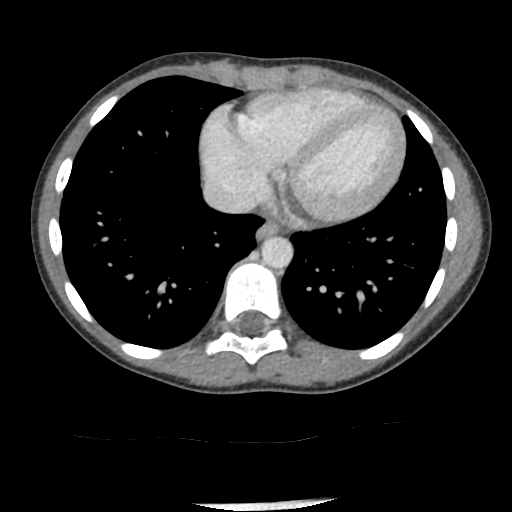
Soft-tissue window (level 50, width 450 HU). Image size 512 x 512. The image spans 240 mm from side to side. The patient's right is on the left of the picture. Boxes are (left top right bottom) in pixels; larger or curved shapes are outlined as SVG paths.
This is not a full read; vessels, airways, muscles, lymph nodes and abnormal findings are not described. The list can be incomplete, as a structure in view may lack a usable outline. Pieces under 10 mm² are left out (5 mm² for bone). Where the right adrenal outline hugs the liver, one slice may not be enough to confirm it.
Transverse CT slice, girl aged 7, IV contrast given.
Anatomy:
[{"structure": "spinal canal", "location": ["outline M247 310H256L263 315L265 322L264 327L262 331L256 335H247L240 331L237 327L238 317L241 313Z"]},
{"structure": "right lung", "location": ["outline M169 76H184L239 91L235 97L218 103L201 122L197 135L199 189L201 199L212 210L222 214H250L260 218L262 223L253 233L254 247L227 270L215 306L199 330L186 341L171 347H151L127 341L110 332L84 302L66 269L60 209L76 155L94 127L135 88Z with a hole M130 271L136 275L128 282L124 278L106 277Z with a hole M168 275L178 286L175 290L168 286L162 297V306L157 310L155 288Z"]},
{"structure": "left lung", "location": ["outline M405 118L427 143L441 175L445 229L437 268L417 308L390 335L366 347H339L325 343L300 326L282 294V279L296 254L291 238L297 232L311 233L347 224L369 214L383 202L400 179L406 162L408 139Z with a hole M387 257L415 267L411 270L399 264H387L384 261Z with a hole M367 279L376 282V294L365 284Z with a hole M357 287L366 295L361 317L357 315Z"]},
{"structure": "heart", "location": ["outline M321 84H338L367 91L381 98L398 114L405 137L404 158L395 183L381 201L355 218L309 230L294 229L256 213H228L211 207L202 195L199 165L200 132L209 114L219 105L251 92Z"]},
{"structure": "esophagus", "location": ["(256 221 286 241)"]},
{"structure": "bones", "location": ["(48 219 61 254)", "(55 158 71 191)", "(65 282 91 320)", "(90 96 116 124)", "(122 344 160 359)", "outline M275 329L279 330L280 335L285 341V348L265 353L253 363L248 362L241 354L234 351L222 350L214 353H208L206 351L208 345L211 342L217 340L225 332H230L239 337L253 339L255 337L262 338L268 332Z", "outline M249 263L262 265L272 273L275 279L279 313L277 317L272 318L258 309H246L237 314L233 319L227 320L225 315V301L229 277L238 267Z", "outline M398 333L402 335L401 339L391 350L384 355L373 359H365L360 356V354L363 351L379 344Z", "(407 110 432 142)", "(425 269 444 306)", "(442 168 454 199)", "(445 218 457 250)"]},
{"structure": "skin surface", "location": ["outline M184 52H223L265 58L317 57L364 66L410 92L455 136L485 190L491 221L489 252L479 281L465 304L418 351L385 373L339 391L205 393L158 381L116 363L90 344L60 313L44 286L32 245V199L42 166L61 133L95 94L151 60Z"]}]